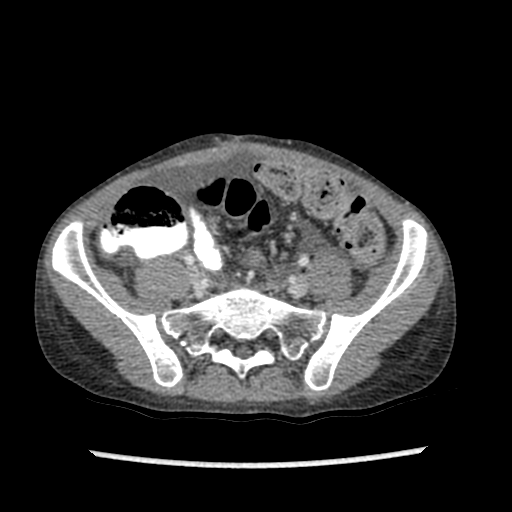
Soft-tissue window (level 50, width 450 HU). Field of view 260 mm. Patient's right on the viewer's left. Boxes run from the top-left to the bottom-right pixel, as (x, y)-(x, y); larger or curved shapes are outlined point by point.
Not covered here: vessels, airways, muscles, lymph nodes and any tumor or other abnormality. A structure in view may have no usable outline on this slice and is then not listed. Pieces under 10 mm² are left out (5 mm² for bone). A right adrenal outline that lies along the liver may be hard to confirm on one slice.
Axial CT image, girl aged 9, with intravenous and oral contrast.
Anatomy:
Small intestine: outline (187, 204) (192, 206) (202, 216) (215, 239) (223, 263) (223, 268) (219, 272) (205, 271) (199, 265) (194, 256) (192, 251) (191, 225) (186, 205). The large intestine is at outline (140, 183) (165, 188) (180, 200) (187, 223) (188, 243) (185, 248) (154, 260) (135, 260) (129, 250) (106, 259) (99, 250) (98, 228) (118, 196); outline (259, 159) (320, 166) (345, 178) (375, 207) (387, 239) (385, 257) (367, 269) (361, 268) (347, 253) (328, 219) (306, 215) (300, 199) (289, 201) (280, 198) (269, 188) (278, 218) (267, 232) (259, 236) (247, 234) (192, 196) (193, 188) (210, 177) (248, 176) (252, 163). Bones: outline (76, 221) (82, 224) (82, 244) (87, 262) (104, 291) (121, 308) (130, 313) (155, 316) (160, 337) (175, 354) (181, 368) (182, 376) (174, 385) (164, 386) (154, 379) (149, 358) (139, 340) (119, 317) (52, 266) (52, 250) (56, 240) (67, 226); outline (240, 289) (253, 290) (297, 308) (324, 312) (322, 332) (315, 344) (292, 359) (281, 351) (279, 337) (269, 327) (249, 338) (237, 337) (222, 327) (216, 327) (206, 341) (216, 352) (227, 349) (234, 357) (246, 360) (265, 350) (273, 357) (270, 363) (250, 367) (242, 377) (240, 375) (245, 372) (242, 364) (236, 371) (214, 361) (210, 352) (194, 357) (187, 351) (181, 352) (164, 329) (161, 321) (164, 313); outline (407, 219) (419, 224) (426, 232) (424, 259) (418, 274) (353, 337) (341, 355) (329, 385) (320, 390) (312, 389) (305, 381) (305, 371) (312, 356) (325, 341) (332, 315) (350, 317) (359, 315) (379, 299) (397, 267) (404, 237) (402, 223). The skin surface is at outline (213, 133) (266, 135) (315, 144) (358, 165) (428, 218) (447, 251) (456, 300) (451, 352) (439, 375) (428, 386) (374, 407) (304, 417) (171, 413) (95, 395) (53, 368) (42, 351) (36, 332) (34, 289) (40, 249) (54, 222) (83, 194) (135, 162) (181, 140).